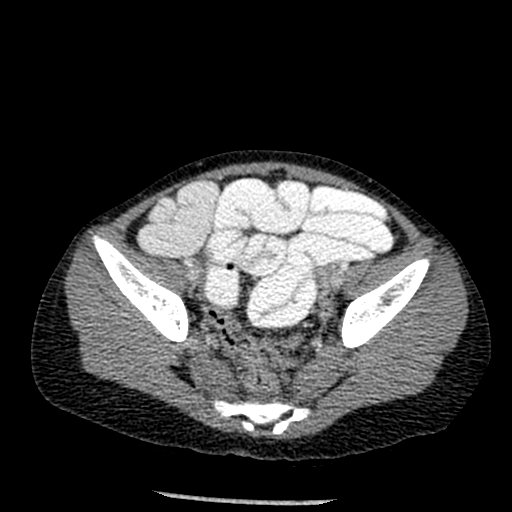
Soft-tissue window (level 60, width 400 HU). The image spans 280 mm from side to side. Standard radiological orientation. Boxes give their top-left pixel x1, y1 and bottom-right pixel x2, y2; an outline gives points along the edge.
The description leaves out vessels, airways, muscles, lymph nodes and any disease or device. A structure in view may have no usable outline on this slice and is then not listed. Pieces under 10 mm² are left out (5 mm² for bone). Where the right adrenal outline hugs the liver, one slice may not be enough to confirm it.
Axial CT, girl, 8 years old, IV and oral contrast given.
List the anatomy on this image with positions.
| Organ or tissue | Where |
|---|---|
| Small intestine | outline [246, 178, 260, 178, 273, 183, 286, 178, 296, 179, 310, 188, 321, 184, 368, 196, 385, 209, 381, 213, 395, 232, 393, 244, 386, 252, 368, 260, 321, 265, 314, 278, 313, 302, 298, 323, 278, 328, 253, 325, 243, 305, 215, 303, 207, 299, 208, 263, 200, 252, 171, 256, 143, 250, 137, 240, 137, 234, 149, 220, 156, 201, 174, 198, 185, 183, 210, 180, 223, 189, 230, 182] |
| Large intestine | outline [328, 292, 333, 294, 335, 303, 321, 342, 310, 355, 290, 369, 287, 387, 273, 395, 258, 397, 250, 394, 238, 380, 234, 369, 210, 348, 200, 329, 201, 310, 214, 305, 237, 315, 257, 338, 285, 336, 310, 319, 317, 309, 319, 298] |
| Bones | outline [95, 236, 108, 242, 144, 276, 146, 275, 147, 278, 180, 298, 188, 320, 184, 339, 174, 341, 167, 338, 131, 303, 109, 274, 94, 243]; outline [220, 401, 231, 405, 266, 405, 276, 403, 290, 407, 286, 411, 282, 412, 275, 419, 263, 422, 256, 422, 243, 413, 237, 413, 228, 416, 222, 415, 222, 412, 218, 410, 215, 405, 216, 402]; x1=242 y1=422 x2=253 y2=430; outline [297, 408, 306, 409, 308, 413, 305, 417, 299, 420, 290, 421, 282, 432, 274, 433, 273, 430, 275, 425, 290, 418, 293, 415, 294, 410]; outline [421, 259, 427, 260, 427, 269, 407, 303, 365, 343, 354, 347, 346, 346, 343, 342, 341, 329, 348, 306, 356, 298, 379, 287, 411, 263] |
| Skin surface | outline [252, 149, 304, 152, 346, 164, 393, 192, 452, 244, 481, 296, 489, 326, 490, 352, 471, 393, 441, 429, 342, 458, 263, 461, 205, 455, 139, 441, 72, 415, 43, 396, 31, 368, 34, 319, 48, 279, 78, 231, 98, 215, 185, 164, 223, 152] |